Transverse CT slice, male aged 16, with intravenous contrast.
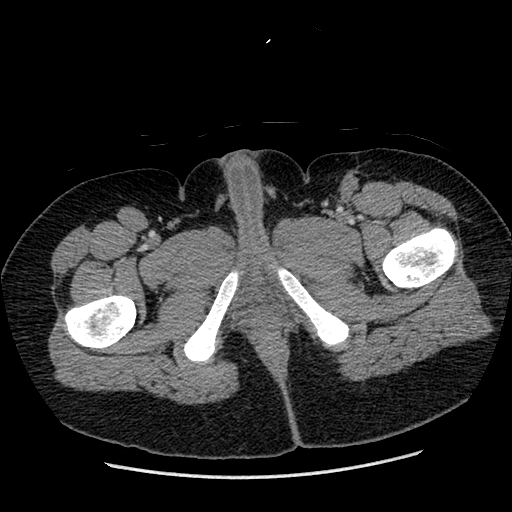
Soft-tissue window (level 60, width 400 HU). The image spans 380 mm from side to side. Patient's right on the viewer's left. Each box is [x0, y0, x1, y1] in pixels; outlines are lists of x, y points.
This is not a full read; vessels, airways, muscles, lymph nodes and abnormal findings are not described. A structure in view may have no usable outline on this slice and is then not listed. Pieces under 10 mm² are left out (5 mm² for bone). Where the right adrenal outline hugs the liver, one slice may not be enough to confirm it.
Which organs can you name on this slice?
Upper right femur and upper left femur.
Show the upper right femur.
Outline 111,296 125,297 133,302 135,318 132,325 124,335 110,345 103,347 83,345 72,335 66,322 66,315 72,309 78,309 94,301; area 14.8 cm².
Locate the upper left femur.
Outline 435,228 446,230 453,241 454,256 451,264 437,277 423,285 414,287 397,285 383,271 387,256 395,248; area 16.1 cm².
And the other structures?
- Remaining bones: outline 232,272 237,275 237,283 233,295 219,323 215,335 213,352 203,361 192,360 186,355 184,346 205,320 222,283; outline 281,270 286,270 299,282 317,304 346,325 347,336 342,341 329,344 319,336 317,329 309,316 285,288 279,275
- Body surface (skin): outline 373,148 406,150 446,162 479,189 510,230 510,293 499,332 479,379 458,407 425,425 372,443 323,449 301,448 276,457 235,460 153,455 87,437 72,430 58,417 24,363 1,292 2,266 24,231 49,204 74,186 93,178 141,168 163,170 181,178 200,163 236,150 275,150 300,164 308,164 326,154